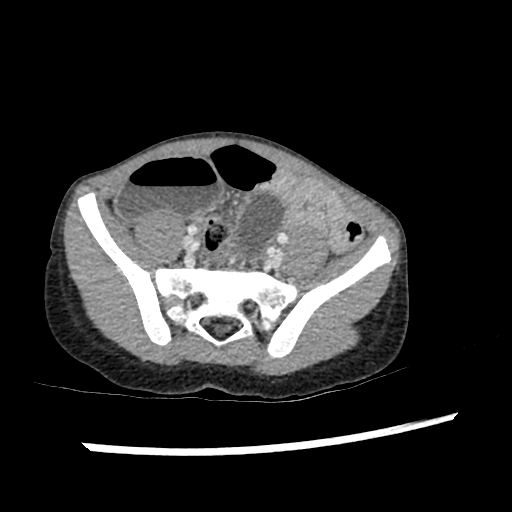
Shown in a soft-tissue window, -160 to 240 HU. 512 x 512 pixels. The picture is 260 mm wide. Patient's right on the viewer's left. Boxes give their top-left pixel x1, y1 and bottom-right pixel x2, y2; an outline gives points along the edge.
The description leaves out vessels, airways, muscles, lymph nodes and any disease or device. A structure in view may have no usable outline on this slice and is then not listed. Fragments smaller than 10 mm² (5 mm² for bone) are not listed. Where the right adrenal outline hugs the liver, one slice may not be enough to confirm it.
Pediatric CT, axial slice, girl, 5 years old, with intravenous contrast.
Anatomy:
Small intestine: outline [233, 142, 328, 185, 363, 223, 361, 243, 350, 252, 335, 254, 322, 229, 311, 224, 299, 224, 282, 229, 276, 235, 259, 265, 226, 266, 220, 263, 219, 257, 234, 231, 243, 197, 239, 191, 227, 187, 220, 205, 196, 225, 165, 208, 150, 211, 134, 222, 121, 219, 115, 212, 114, 195, 138, 165, 166, 154, 206, 154, 219, 145]. Large intestine at outline [215, 212, 219, 213, 230, 222, 232, 230, 228, 240, 219, 252, 217, 258, 212, 263, 200, 263, 198, 261, 198, 250, 201, 242, 200, 229, 203, 221, 209, 215]. Skeleton: outline [89, 193, 95, 196, 100, 217, 110, 237, 135, 264, 149, 273, 161, 316, 169, 330, 170, 339, 163, 345, 151, 340, 143, 325, 135, 294, 127, 278, 98, 243, 81, 214, 78, 199]; outline [187, 267, 265, 274, 294, 287, 296, 295, 280, 310, 268, 328, 262, 323, 260, 305, 250, 297, 244, 298, 237, 305, 237, 311, 249, 322, 251, 334, 217, 345, 188, 329, 184, 317, 174, 319, 168, 314, 171, 308, 179, 306, 181, 313, 186, 316, 206, 304, 208, 298, 202, 291, 194, 291, 181, 298, 174, 293, 165, 296, 158, 289, 155, 277, 157, 270] with a hole [211, 315, 235, 317, 243, 326, 220, 342, 199, 324, 202, 317]; outline [380, 236, 385, 239, 387, 244, 390, 253, 389, 261, 379, 265, 320, 304, 303, 326, 290, 351, 281, 357, 272, 356, 268, 351, 271, 339, 301, 298, 311, 290, 330, 282, 352, 268]. Outer skin contour at outline [203, 132, 251, 136, 284, 146, 374, 199, 394, 215, 406, 245, 408, 323, 398, 355, 384, 369, 323, 393, 281, 400, 217, 391, 161, 396, 110, 382, 71, 356, 57, 342, 46, 318, 44, 278, 54, 221, 69, 188, 83, 176, 131, 158, 161, 142].